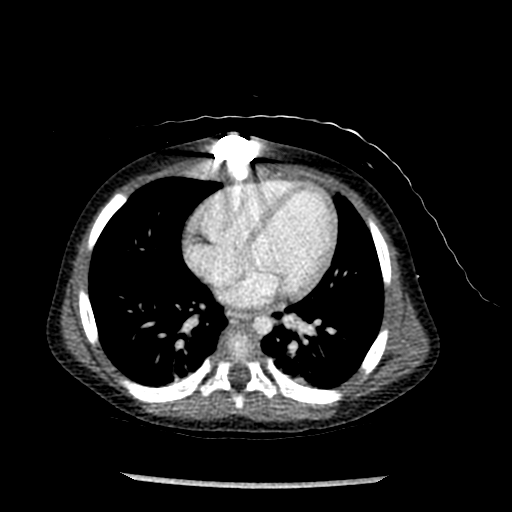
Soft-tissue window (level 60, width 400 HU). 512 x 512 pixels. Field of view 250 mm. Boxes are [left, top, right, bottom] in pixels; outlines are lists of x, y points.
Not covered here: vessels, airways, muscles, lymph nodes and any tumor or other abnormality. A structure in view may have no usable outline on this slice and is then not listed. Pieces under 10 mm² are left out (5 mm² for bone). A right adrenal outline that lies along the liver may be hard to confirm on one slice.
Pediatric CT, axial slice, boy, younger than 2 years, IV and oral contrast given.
Anatomy:
| Label | Position |
|---|---|
| Right lung | outline 163,178 189,178 220,185 188,214 181,228 179,248 186,267 207,288 212,301 221,308 226,323 217,336 214,349 196,367 185,365 181,373 173,372 168,381 148,383 127,375 106,353 90,301 89,276 94,248 110,219 137,190 with a hole 193,301 206,301 211,306 192,331 188,352 176,353 170,337 160,339 156,335 161,331 173,333 190,314 187,310 |
| Heart | outline 270,180 309,182 327,193 336,216 331,258 312,288 291,303 273,308 228,305 186,263 182,249 186,224 196,208 222,188 |
| Esophagus | [225, 309, 255, 322] |
| Spinal canal | outline 237,362 245,364 250,370 250,380 243,389 234,388 230,384 227,377 228,368 233,363 |
| Left lung | outline 337,194 351,203 369,230 381,272 384,307 377,335 356,371 334,387 321,388 282,371 262,350 261,341 279,324 291,330 309,329 295,314 285,309 310,292 330,265 337,239 338,220 334,205 |
| Skeleton | outline 81,292 83,292 87,297 95,322 96,338 93,342 90,341 86,335 82,324 82,319 80,316 79,299; outline 117,194 120,194 125,198 124,202 107,220 94,243 90,247 89,237 95,221 102,210; outline 206,360 209,361 209,370 202,377 191,393 179,399 164,402 145,401 132,394 124,383 126,381 148,388 167,387 180,382 195,373; outline 220,363 229,364 226,374 227,380 229,382 229,389 216,388 208,394 204,395 201,388 205,386 208,382 210,385 213,383; [234, 166, 245, 178]; [235, 397, 242, 407]; outline 251,362 258,363 264,376 275,388 275,393 271,397 269,397 259,389 248,390 246,388 252,378 250,368 248,365; outline 268,360 271,360 274,367 279,372 297,384 319,390 334,391 340,395 334,401 322,404 302,402 286,396 281,391 279,384 270,371 268,367; outline 383,331 387,332 383,352 375,366 367,373 362,366 363,362 370,348 380,333; outline 370,222 372,222 375,225 387,247 391,271 389,282 384,280 380,260 370,227 |
| Outer skin contour | outline 228,132 311,150 351,168 379,192 397,218 437,330 439,348 426,376 376,411 343,425 296,433 216,433 163,427 137,419 108,403 70,374 52,353 46,327 60,265 70,234 93,194 114,173 145,155 |